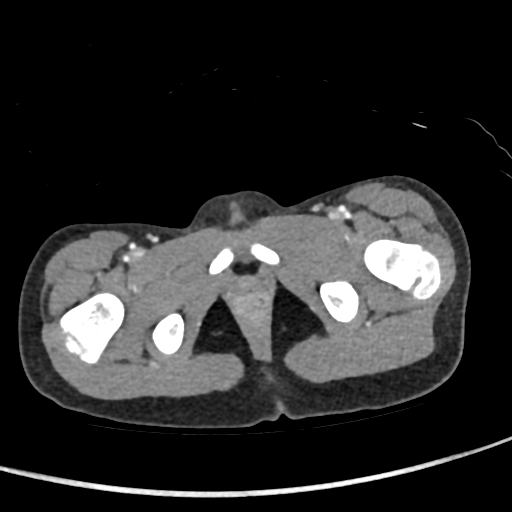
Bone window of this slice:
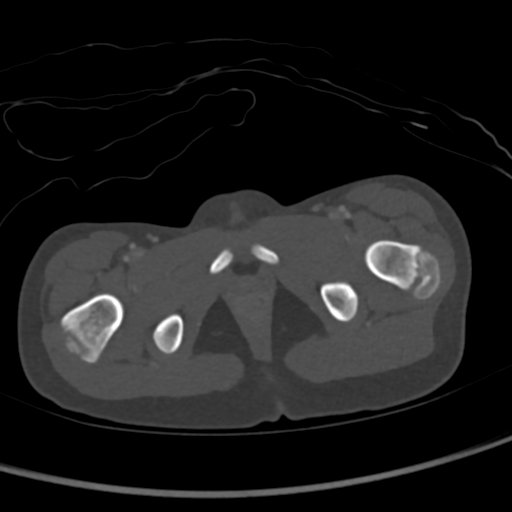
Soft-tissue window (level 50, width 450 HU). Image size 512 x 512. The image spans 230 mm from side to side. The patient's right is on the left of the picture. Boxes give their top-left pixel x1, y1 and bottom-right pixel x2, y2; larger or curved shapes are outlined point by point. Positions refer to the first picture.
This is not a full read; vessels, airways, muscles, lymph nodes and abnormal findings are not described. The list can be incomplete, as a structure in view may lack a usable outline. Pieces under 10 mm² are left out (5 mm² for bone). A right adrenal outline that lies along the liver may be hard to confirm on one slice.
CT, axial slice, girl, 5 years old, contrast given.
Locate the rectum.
Outline [258, 291, 265, 292, 269, 296, 269, 304, 265, 315, 261, 321, 256, 324, 250, 324, 240, 316, 233, 304, 233, 300, 241, 294].
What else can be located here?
- Right proximal femur: outline [99, 294, 109, 294, 115, 297, 120, 302, 123, 313, 119, 325, 107, 340, 98, 358, 94, 362, 88, 362, 68, 349, 66, 346, 67, 335, 60, 321, 68, 312]
- Left proximal femur: outline [378, 240, 414, 244, 433, 255, 437, 260, 440, 272, 439, 284, 434, 292, 426, 298, 419, 298, 414, 295, 415, 287, 422, 280, 419, 275, 408, 288, 404, 289, 371, 272, 366, 264, 365, 251]
- Other bones: outline [173, 313, 178, 314, 183, 321, 183, 335, 179, 347, 174, 352, 166, 354, 156, 346, 152, 335, 156, 326, 164, 318]; x1=209 y1=248 x2=233 y2=274; x1=251 y1=244 x2=279 y2=264; outline [336, 281, 347, 282, 358, 296, 358, 306, 356, 314, 347, 322, 339, 321, 333, 317, 325, 306, 320, 295, 320, 288, 323, 284]
- Outer skin contour: outline [379, 176, 403, 176, 428, 186, 454, 212, 467, 241, 470, 283, 463, 348, 450, 376, 429, 393, 398, 405, 344, 415, 284, 419, 231, 429, 182, 429, 119, 423, 72, 411, 43, 395, 28, 378, 18, 341, 20, 294, 35, 254, 55, 232, 82, 223, 176, 226, 186, 222, 206, 202, 223, 194, 250, 191, 291, 203]